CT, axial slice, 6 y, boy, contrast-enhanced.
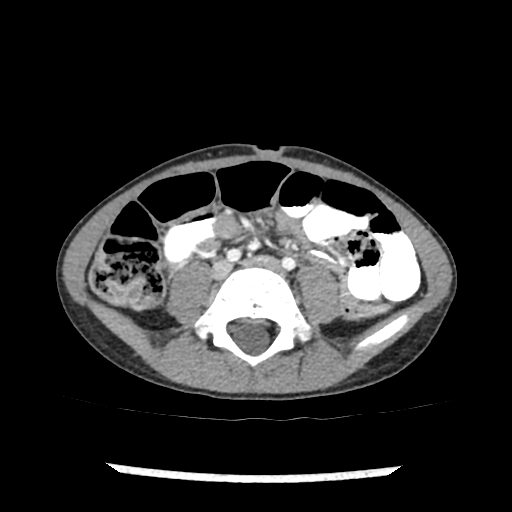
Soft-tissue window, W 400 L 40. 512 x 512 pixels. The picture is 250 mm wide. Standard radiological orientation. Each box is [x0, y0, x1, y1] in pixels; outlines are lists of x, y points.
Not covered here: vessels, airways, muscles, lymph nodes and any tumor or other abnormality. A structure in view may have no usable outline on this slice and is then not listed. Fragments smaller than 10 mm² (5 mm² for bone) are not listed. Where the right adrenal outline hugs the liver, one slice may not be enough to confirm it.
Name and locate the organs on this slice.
Large intestine: outline 255,158 280,160 292,168 277,190 274,208 240,213 216,200 171,223 160,223 151,216 158,230 161,270 166,281 165,293 155,308 135,311 113,306 89,287 88,268 106,229 127,199 139,200 137,195 146,184 171,174 209,170; outline 298,254 314,256 342,266 347,272 347,287 353,296 359,300 371,304 389,303 392,305 392,307 380,314 371,317 354,320 345,318 341,313 339,304 339,275 318,263 299,257; 33.8 cm²
Small intestine: outline 203,211 229,212 233,214 241,225 241,232 230,239 216,239 211,249 206,251 194,250 189,259 168,265 163,251 163,243 167,231 178,222; outline 297,170 364,186 391,209 407,233 419,265 420,283 411,297 402,301 383,299 379,302 362,299 351,291 349,272 344,266 303,250 294,235 275,229 278,193 284,181; 34.7 cm²
Bones: outline 247,268 262,268 280,275 300,314 311,327 311,335 307,340 296,340 289,349 281,349 254,365 229,349 215,345 211,331 205,337 200,336 199,331 203,326 195,324 210,307 226,279 with a hole 241,316 267,317 281,326 273,343 259,356 243,353 226,333 225,324; outline 403,315 406,316 405,323 389,337 377,343 369,343 365,346 358,346 367,337
Skin surface: outline 223,144 241,144 262,150 301,147 332,156 402,200 437,232 453,259 455,291 437,332 411,363 379,382 333,395 269,401 220,399 177,391 137,377 109,361 83,338 69,319 57,286 59,254 72,229 90,210 130,182 182,155